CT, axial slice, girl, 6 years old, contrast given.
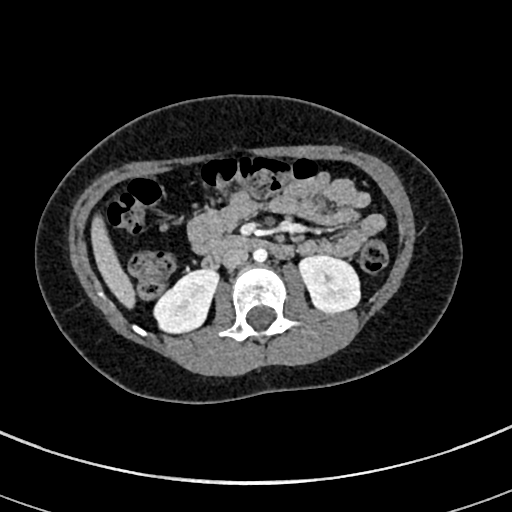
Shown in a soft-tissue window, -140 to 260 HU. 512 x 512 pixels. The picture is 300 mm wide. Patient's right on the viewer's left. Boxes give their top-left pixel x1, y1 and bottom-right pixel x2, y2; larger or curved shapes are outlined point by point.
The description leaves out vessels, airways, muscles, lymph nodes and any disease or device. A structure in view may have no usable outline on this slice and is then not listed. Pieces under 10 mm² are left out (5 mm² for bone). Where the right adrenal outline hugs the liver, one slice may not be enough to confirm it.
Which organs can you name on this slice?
Spinal canal, liver, duodenum, small intestine, large intestine, right kidney and left kidney.
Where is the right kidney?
Outline [199, 269, 216, 272, 219, 277, 205, 320, 196, 329, 183, 333, 170, 333, 162, 330, 153, 315, 156, 302, 183, 276]; 10.0 cm².
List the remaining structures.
Spinal canal: outline [259, 304, 269, 306, 273, 310, 274, 314, 274, 319, 272, 323, 263, 329, 256, 329, 250, 326, 247, 321, 247, 314, 249, 310, 252, 307]
Liver: outline [97, 214, 101, 216, 105, 232, 119, 265, 133, 287, 134, 304, 130, 308, 125, 306, 110, 290, 96, 264, 91, 240, 91, 222]; 6.2 cm²
Duodenum: outline [231, 234, 266, 239, 277, 244, 291, 244, 294, 246, 294, 250, 290, 257, 286, 259, 279, 259, 275, 257, 264, 246, 255, 246, 249, 251, 232, 248, 223, 255, 216, 269, 203, 267, 200, 264, 203, 258]; 4.6 cm²
Small intestine: outline [322, 170, 329, 173, 330, 181, 349, 178, 358, 190, 369, 192, 370, 203, 355, 209, 362, 220, 373, 213, 380, 213, 385, 219, 385, 227, 366, 239, 351, 257, 323, 253, 300, 255, 297, 251, 298, 245, 305, 240, 339, 237, 349, 228, 348, 225, 325, 226, 297, 215, 262, 210, 235, 227, 204, 254, 194, 251, 188, 238, 187, 224, 197, 214, 223, 207, 237, 190, 258, 202, 266, 202, 276, 197, 290, 181, 314, 178]; 27.2 cm²
Large intestine: outline [134, 176, 149, 176, 155, 179, 163, 191, 161, 200, 157, 204, 145, 209, 147, 230, 139, 235, 131, 235, 123, 228, 110, 226, 104, 215, 104, 209, 107, 203]; outline [145, 248, 168, 250, 176, 255, 176, 266, 167, 281, 167, 287, 156, 298, 150, 301, 144, 301, 139, 298, 135, 290, 136, 279, 126, 270, 126, 263, 130, 255, 136, 250]; outline [228, 155, 263, 156, 286, 161, 293, 161, 297, 157, 307, 157, 317, 162, 319, 171, 315, 176, 307, 179, 291, 179, 279, 193, 260, 200, 252, 196, 236, 181, 231, 184, 229, 193, 222, 195, 200, 180, 198, 169, 204, 161, 210, 158]; outline [372, 238, 377, 238, 385, 243, 388, 251, 389, 262, 386, 267, 381, 271, 374, 274, 368, 274, 361, 269, 359, 265, 359, 257, 363, 245]; 30.2 cm²
Left kidney: outline [315, 255, 339, 258, 353, 268, 360, 286, 360, 298, 356, 305, 349, 309, 334, 312, 324, 312, 314, 306, 300, 274, 298, 264, 302, 259]; 9.5 cm²
Bones: x1=133 y1=326 x2=145 y2=335; outline [254, 269, 268, 270, 280, 279, 285, 290, 281, 314, 285, 319, 296, 323, 281, 333, 269, 335, 264, 333, 278, 315, 272, 307, 259, 303, 251, 307, 245, 315, 246, 323, 256, 335, 249, 335, 242, 340, 237, 340, 228, 335, 220, 335, 220, 332, 230, 329, 236, 320, 233, 299, 236, 280, 243, 273]
Skin surface: outline [222, 94, 288, 96, 331, 108, 392, 139, 415, 155, 436, 177, 459, 225, 461, 266, 455, 289, 442, 316, 426, 338, 406, 356, 374, 373, 337, 385, 277, 391, 218, 403, 176, 403, 142, 397, 123, 389, 96, 370, 61, 332, 40, 291, 34, 262, 38, 224, 58, 184, 96, 144, 129, 121, 175, 102]